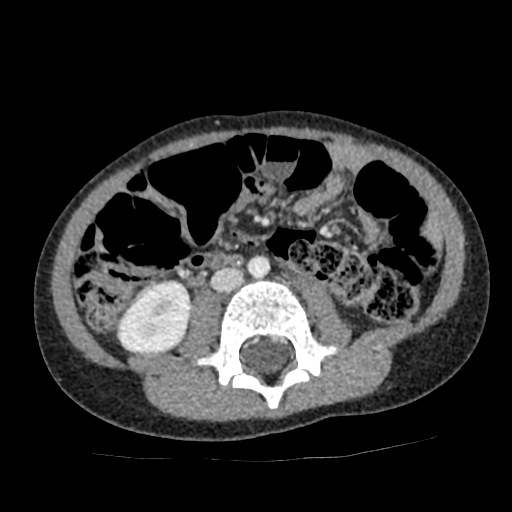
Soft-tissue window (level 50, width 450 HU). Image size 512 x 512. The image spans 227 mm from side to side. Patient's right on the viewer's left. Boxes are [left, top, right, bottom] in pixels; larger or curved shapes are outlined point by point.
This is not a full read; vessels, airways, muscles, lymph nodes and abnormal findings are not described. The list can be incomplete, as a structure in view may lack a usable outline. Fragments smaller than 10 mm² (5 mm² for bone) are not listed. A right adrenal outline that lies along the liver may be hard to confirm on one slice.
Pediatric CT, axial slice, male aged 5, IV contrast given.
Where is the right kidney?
Outline 165,280 180,283 187,293 189,317 183,338 175,347 155,353 141,353 126,348 118,339 117,329 128,308 150,286.
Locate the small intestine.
Outline 141,164 144,164 146,166 145,178 149,186 168,199 175,206 174,209 170,209 141,193 123,189 122,186 126,178; [188, 252, 244, 269]; outline 243,131 273,131 328,140 368,152 398,167 421,188 441,226 444,247 438,269 429,275 420,262 399,245 385,243 372,247 366,241 356,205 345,185 333,202 303,215 291,208 291,196 280,189 264,204 251,205 232,215 231,211 246,183 246,175 226,139.
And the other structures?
Large intestine: outline 114,192 138,194 179,218 187,234 191,254 174,271 149,284 128,303 115,327 106,335 98,336 89,329 78,308 71,280 71,259 85,226; outline 214,142 222,142 227,147 244,178 227,217 231,224 251,234 267,232 275,227 311,229 323,240 357,252 375,252 388,245 398,248 411,256 424,273 418,313 404,322 383,322 344,302 321,282 290,269 271,254 233,237 220,235 202,247 194,244 180,207 149,183 147,170 158,158
Bones: outline 258,281 285,286 305,313 312,338 321,346 335,348 319,362 319,374 306,370 309,379 288,386 275,408 268,405 260,392 233,387 233,376 225,385 221,384 214,365 198,363 220,347 222,322 232,298 243,287 with a hole 258,333 285,336 294,345 297,367 285,376 281,386 262,386 254,377 242,372 239,347 247,337
Skin surface: outline 271,111 312,112 379,132 424,156 457,187 477,221 489,270 485,322 471,354 445,382 404,405 374,413 329,418 250,439 217,442 167,439 130,431 93,415 71,399 55,381 44,361 36,334 34,284 40,254 52,227 89,180 154,134 203,116